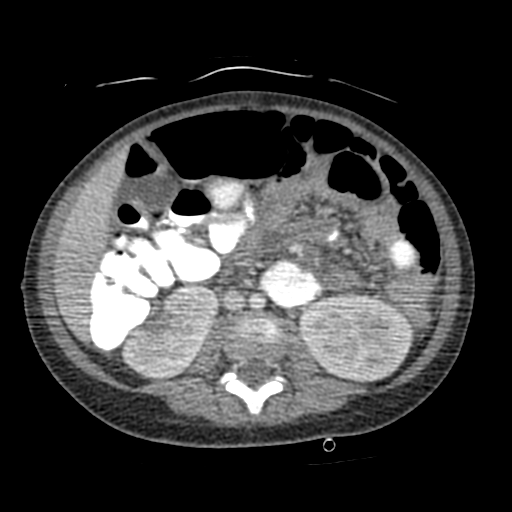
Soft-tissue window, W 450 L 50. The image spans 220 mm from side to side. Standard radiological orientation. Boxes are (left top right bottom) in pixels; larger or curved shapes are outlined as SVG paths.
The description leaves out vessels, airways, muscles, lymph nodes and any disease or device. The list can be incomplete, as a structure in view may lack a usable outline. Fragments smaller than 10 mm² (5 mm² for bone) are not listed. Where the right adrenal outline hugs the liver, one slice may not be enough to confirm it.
Axial CT image, 2 y, boy, with intravenous and oral contrast.
Outlined structures:
Liver: outline M123 146H127L125 161L103 252L87 298L89 338L85 343L68 326L58 306L54 281L55 251L64 224L82 190L98 169Z
Large intestine: outline M270 108L280 110L286 116L281 131L287 151L281 169L265 182L248 184L236 210L211 211L205 217L213 223L244 219L247 223L245 234L221 257V266L216 273L206 279L177 281L164 287L152 299L144 320L130 329L117 347L111 350L97 347L90 334V293L106 252L130 145L148 130L185 116L226 109L266 111Z; (258 259 321 308); (290 113 353 154); (389 238 416 271)
Right kidney: outline M187 284L205 286L217 298V307L207 333L191 362L180 373L162 379L146 377L124 363V342L132 331L149 324L157 316L173 291Z
Gallbladder: (130 175 174 211)
Small intestine: outline M284 128L289 129L294 140L317 156L327 157L346 151L357 134L403 165L433 210L442 246V268L430 289L431 322L427 329L416 328L385 292L392 281L402 274L411 273L418 264V251L408 238L399 236L382 251L369 249L357 218L331 201L341 223V238L335 245L317 247L272 231L257 255L246 256L240 252L238 244L249 232V220L244 215L219 220L208 218L214 213L238 212L249 187L266 185L282 173L289 155V140Z
Left kidney: outline M338 294L376 298L396 308L407 321L411 332L409 348L401 364L389 375L372 381L344 379L326 369L307 348L300 332L301 315L318 300Z
Bones: outline M230 372L234 373L237 380H239L253 391H257L264 384L272 381L278 376L283 379L280 383L282 385V389L268 396L263 401L259 411L257 413H252L246 402L238 395L229 392L225 388V385L227 383L226 382H221V379L224 375Z; (253 318 276 337)
Skin surface: outline M241 91L310 98L368 120L393 137L433 174L461 218L474 268L473 306L463 343L438 386L411 411L383 427L332 440L250 448H194L149 441L108 425L79 404L51 374L33 342L22 297L24 263L38 217L64 177L95 146L137 118L182 102Z